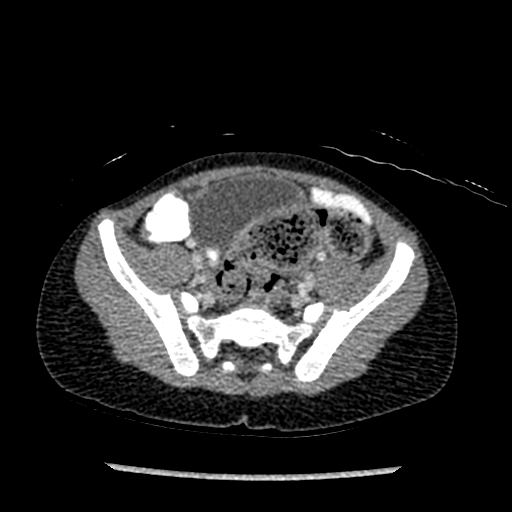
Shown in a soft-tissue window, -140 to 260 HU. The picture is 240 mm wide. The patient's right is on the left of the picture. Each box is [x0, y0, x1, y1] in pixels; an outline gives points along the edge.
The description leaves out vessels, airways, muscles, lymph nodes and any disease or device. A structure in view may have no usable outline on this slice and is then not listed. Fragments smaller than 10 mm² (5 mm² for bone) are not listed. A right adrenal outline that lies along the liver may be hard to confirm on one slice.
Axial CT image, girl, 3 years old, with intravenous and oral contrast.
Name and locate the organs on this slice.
Small intestine: [140, 190, 189, 243]; [199, 245, 219, 265]; outline 306,184 312,184 323,188 337,190 357,196 366,205 370,212 372,221 368,221 350,209 340,206 325,205 312,201 306,192; 7.6 cm²
Urinary bladder: outline 256,173 271,174 299,186 304,192 305,201 250,224 232,240 223,255 213,244 198,243 189,221 190,203 196,192 213,182; 12.1 cm²
Large intestine: outline 305,206 333,208 358,217 371,234 367,252 349,261 333,255 325,247 317,249 311,257 301,288 284,301 261,303 219,296 212,287 209,274 241,234 260,222; 21.0 cm²
Bones: outline 105,219 113,223 113,233 120,252 138,279 158,295 169,294 176,308 181,329 197,359 198,367 192,375 183,375 174,368 163,340 152,321 109,268 98,229 99,224; [181, 292, 197, 312]; outline 243,308 263,310 289,327 308,324 312,327 311,332 297,343 286,363 283,363 278,356 280,345 272,341 247,346 233,339 223,338 217,345 215,355 211,358 207,357 202,351 201,343 195,332 190,329 187,319 191,316 198,316 204,320 215,319; outline 398,242 406,244 414,253 404,280 396,290 352,328 315,379 299,380 295,372 296,366 325,327 334,310 348,311 375,288 387,273 394,259; [304, 302, 324, 322]
Skin surface: outline 228,151 286,152 332,164 371,187 417,227 443,270 457,316 455,358 449,376 438,392 414,405 355,423 285,432 200,427 150,419 74,395 52,378 38,349 37,308 48,269 71,232 96,210 169,170 197,158